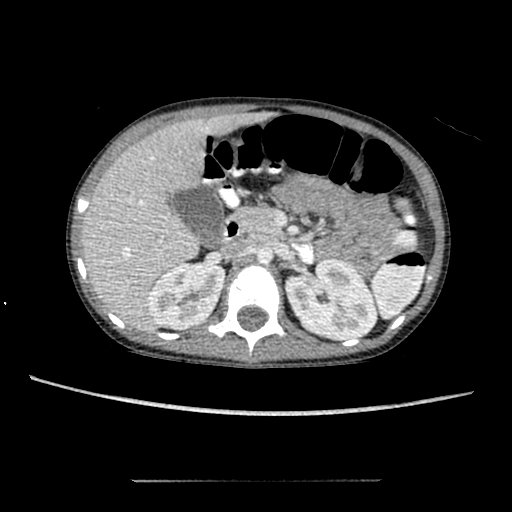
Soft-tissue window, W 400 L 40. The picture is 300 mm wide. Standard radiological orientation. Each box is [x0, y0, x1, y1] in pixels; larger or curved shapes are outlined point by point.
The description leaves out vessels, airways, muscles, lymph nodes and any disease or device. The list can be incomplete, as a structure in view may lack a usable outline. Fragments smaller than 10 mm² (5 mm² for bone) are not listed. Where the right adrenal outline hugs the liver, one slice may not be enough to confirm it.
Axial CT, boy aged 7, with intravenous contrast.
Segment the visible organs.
[{"structure": "liver", "location": ["outline 247,112 271,112 273,115 222,133 207,132 198,183 169,193 172,212 197,242 198,250 195,256 161,272 147,290 145,308 158,331 147,333 128,325 96,294 84,258 82,226 98,183 123,151 165,126 182,120"]},
{"structure": "right kidney", "location": ["outline 184,263 221,267 224,271 224,280 219,296 207,318 197,325 185,329 162,327 155,323 150,315 148,296 162,275"]},
{"structure": "gallbladder", "location": ["outline 197,187 205,187 212,191 217,196 222,209 223,222 219,243 215,248 205,246 186,227 175,212 170,200 171,195 175,192"]},
{"structure": "large bowel", "location": ["outline 286,113 327,118 387,143 405,168 402,182 389,193 366,195 351,192 323,176 287,167 278,174 262,171 252,175 246,172 235,181 241,202 228,209 218,193 202,180 206,135 226,134", "outline 404,223 416,225 418,251 426,260 425,273 414,299 393,317 382,319 371,288 371,281 381,264 396,254 395,238", "outline 396,194 405,195 411,201 413,211 404,214 403,220 396,211 393,204 392,199 393,196"]},
{"structure": "duodenum", "location": ["outline 242,206 246,206 243,213 243,222 248,230 268,236 287,237 299,242 313,240 312,245 314,255 312,263 309,264 301,260 294,251 291,244 288,242 248,239 235,240 223,244 221,239 226,218 230,213"]},
{"structure": "vertebral canal", "location": ["outline 247,306 260,307 265,311 265,321 257,329 246,329 237,318 237,314 240,309"]},
{"structure": "pancreas", "location": ["outline 253,207 274,208 271,215 271,221 275,227 281,229 281,232 277,234 265,233 253,230 248,227 245,222 245,215 247,210"]},
{"structure": "small bowel", "location": ["outline 292,173 320,178 357,196 388,196 389,210 399,218 401,225 392,238 393,253 380,261 368,279 344,259 327,257 315,260 315,242 334,222 322,215 291,212 274,202 270,188", "[404, 214, 416, 223]"]},
{"structure": "left kidney", "location": ["outline 330,259 350,265 362,277 373,299 377,319 360,337 333,340 313,333 302,324 288,299 285,282 289,276 316,278 317,265"]},
{"structure": "bone", "location": ["[78, 199, 88, 211]", "[78, 258, 86, 278]", "[109, 314, 123, 327]", "[159, 333, 178, 339]", "outline 253,265 260,266 269,272 277,287 279,302 276,319 283,333 281,335 271,333 259,338 250,351 247,340 234,331 226,331 219,336 208,328 211,325 214,326 220,323 225,318 228,311 230,286 242,270 with a hole 254,303 269,314 269,319 258,330 249,332 241,328 236,319 236,313 243,305", "[343, 339, 357, 345]", "[391, 316, 403, 328]"]},
{"structure": "body surface (skin)", "location": ["outline 214,96 298,99 346,108 389,127 428,164 441,189 449,220 447,271 429,312 394,348 366,361 342,365 257,369 228,367 135,353 114,341 93,319 76,290 66,253 68,211 80,178 101,149 137,118 173,102"]}]